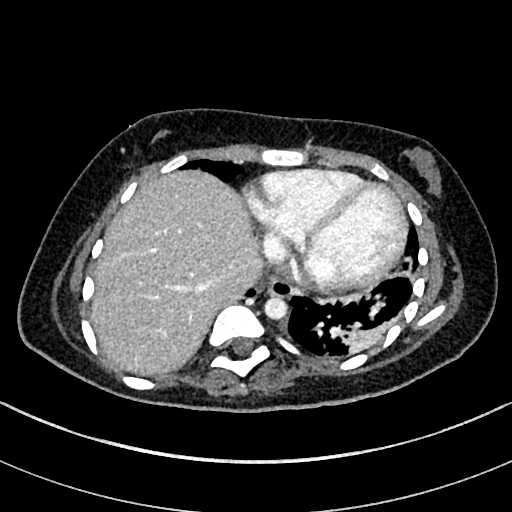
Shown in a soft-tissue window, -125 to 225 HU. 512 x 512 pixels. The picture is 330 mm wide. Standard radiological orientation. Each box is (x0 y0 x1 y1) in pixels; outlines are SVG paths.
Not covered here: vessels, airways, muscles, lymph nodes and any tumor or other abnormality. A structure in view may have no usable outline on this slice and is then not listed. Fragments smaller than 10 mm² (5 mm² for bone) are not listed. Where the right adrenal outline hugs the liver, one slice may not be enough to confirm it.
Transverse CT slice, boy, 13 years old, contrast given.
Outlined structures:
The liver is at outline M190 170L213 176L242 200L254 231L263 271L241 292L221 303L199 346L179 367L164 373L130 371L108 358L93 326L95 276L104 235L115 216L139 189L159 178Z. Right lung at outline M205 160L211 162H228L234 165L238 171L226 180L206 170L203 168L201 164L195 167L188 165L193 162Z. Spinal canal at outline M239 337L249 338L252 342L251 351L245 355H239L233 349V343Z. The heart is at outline M292 166L356 170L377 178L396 193L405 211L407 234L400 259L387 273L358 289L318 293L285 279L270 268L242 189L250 177L261 171Z. Esophagus at outline M275 279L284 280L289 282L293 286L292 292L287 297H279L271 293L269 288L270 284Z. Left lung: outline M393 278H404L409 282L411 293L406 302L393 316L372 327H365L359 321L344 326L339 324L331 326L328 330L330 336L338 339L344 347L341 353L315 354L302 347L290 335L288 331L290 302L295 296L309 298L320 305L369 302L368 315L373 318L385 305L384 297L374 290L382 282Z; (407 230 417 257). Bones at (82 277 94 299); outline M83 321H86L92 329L95 338V353L90 349L84 337L82 330Z; (92 240 102 257); (121 183 136 202); outline M125 377L140 378L150 382L153 385L147 389H137L129 386L124 381Z; (161 156 185 172); outline M230 306H242L248 309L262 327L263 332L258 336L252 337L243 335L234 336L226 339L218 345H213L210 342V338L214 330L216 320L218 316Z; outline M261 346L266 347L269 352L268 356L254 365L243 376L239 375L231 369L220 366H213L211 364L216 358L220 356L225 357L231 361L246 360L250 358L252 356V353Z; outline M268 150L297 152L301 154L302 159L300 163L292 165L272 164L265 161L263 158L264 152Z; (281 340 297 353); outline M361 354L366 356V358L360 365L350 369H343L341 367V365L344 362Z; (372 164 387 179); (384 325 400 347); (404 302 417 321); (408 203 421 224); (413 278 424 296); (418 248 427 264); (418 305 444 325). The skin surface is at outline M189 108L355 121L411 134L432 145L452 166L469 192L493 247L497 293L493 311L481 334L450 363L392 393L346 405L251 414L193 411L124 399L73 377L33 351L23 341L18 329V301L30 265L61 201L89 162L130 125L152 114Z.